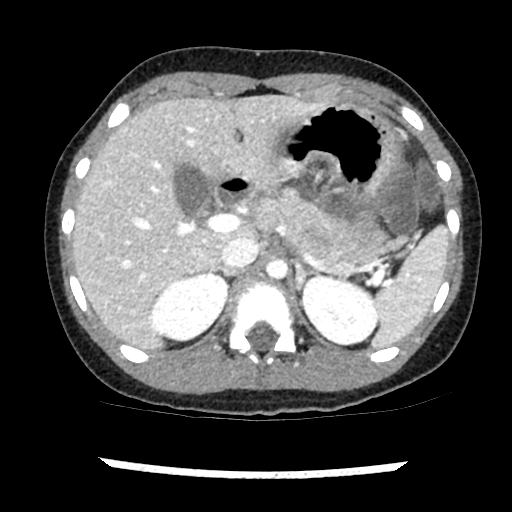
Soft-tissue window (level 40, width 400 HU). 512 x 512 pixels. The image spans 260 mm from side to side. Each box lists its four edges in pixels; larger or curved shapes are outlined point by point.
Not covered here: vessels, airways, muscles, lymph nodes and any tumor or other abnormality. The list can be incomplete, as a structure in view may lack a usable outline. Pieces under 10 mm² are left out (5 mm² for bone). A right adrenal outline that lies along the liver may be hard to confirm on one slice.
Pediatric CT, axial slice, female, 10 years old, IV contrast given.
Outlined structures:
Vertebral canal: left=249, top=326, right=277, bottom=351
Liver: outline (267, 95) (325, 104) (283, 125) (276, 137) (277, 180) (281, 187) (297, 192) (297, 208) (269, 235) (265, 235) (257, 227) (246, 204) (256, 189) (252, 178) (233, 174) (212, 182) (191, 159) (176, 161) (171, 169) (171, 192) (175, 205) (187, 220) (216, 234) (227, 234) (241, 225) (248, 225) (256, 230) (258, 237) (241, 235) (230, 239) (220, 248) (220, 264) (216, 270) (175, 279) (154, 296) (147, 308) (146, 321) (148, 327) (165, 342) (163, 347) (147, 350) (122, 340) (93, 309) (74, 260) (76, 213) (93, 161) (123, 124) (155, 104) (180, 99) (231, 100)
Gallbladder: left=172, top=161, right=211, bottom=219
Spleen: outline (440, 225) (447, 229) (447, 251) (443, 273) (427, 313) (402, 339) (373, 347) (371, 342) (381, 327) (375, 301) (377, 294) (395, 282) (402, 266) (419, 242)
Stomach: outline (331, 103) (353, 103) (369, 108) (386, 118) (399, 137) (399, 154) (393, 170) (371, 199) (353, 199) (344, 183) (334, 181) (323, 157) (315, 160) (295, 179) (282, 182) (278, 178) (276, 145) (282, 129)
Pancreas: outline (303, 199) (330, 217) (344, 219) (352, 229) (382, 228) (388, 238) (379, 255) (362, 264) (347, 259) (331, 265) (310, 253) (294, 248) (285, 239) (287, 227) (283, 224) (297, 211)
Duodenum: left=214, top=176, right=253, bottom=207
Large bowel: outline (402, 144) (405, 150) (405, 163) (413, 166) (423, 156) (435, 171) (442, 192) (441, 203) (433, 213) (425, 209) (421, 211) (412, 234) (395, 233) (390, 230) (382, 221) (377, 204) (379, 196) (394, 174) (401, 156)
Right adrenal: left=222, top=267, right=238, bottom=275
Left adrenal: left=295, top=261, right=318, bottom=289
Right kidney: outline (205, 273) (220, 276) (227, 286) (225, 303) (212, 324) (198, 335) (186, 340) (173, 339) (156, 332) (149, 321) (150, 309) (156, 297) (176, 281)
Left kidney: outline (318, 276) (330, 276) (350, 282) (369, 293) (376, 309) (377, 322) (365, 339) (349, 345) (337, 344) (326, 339) (310, 321) (304, 311) (303, 288) (308, 280)
Bone: left=62, top=210, right=74, bottom=232; left=70, top=277, right=85, bottom=308; left=76, top=158, right=89, bottom=177; left=108, top=104, right=128, bottom=126; left=121, top=346, right=146, bottom=361; outline (259, 283) (274, 287) (282, 294) (285, 300) (290, 320) (289, 326) (293, 334) (294, 348) (292, 351) (275, 349) (279, 333) (270, 323) (262, 319) (246, 330) (244, 336) (249, 347) (245, 351) (234, 348) (230, 344) (230, 336) (235, 325) (240, 297); left=371, top=348, right=397, bottom=361; left=403, top=108, right=422, bottom=129; left=434, top=283, right=447, bottom=310; left=436, top=161, right=450, bottom=180; left=448, top=211, right=459, bottom=232
Body surface (skin): outline (196, 46) (319, 50) (373, 62) (411, 86) (456, 141) (467, 158) (477, 185) (481, 210) (481, 252) (467, 325) (453, 351) (434, 370) (399, 389) (336, 411) (220, 415) (171, 409) (128, 398) (98, 379) (78, 356) (60, 321) (46, 269) (44, 221) (52, 175) (70, 140) (129, 71) (163, 52)